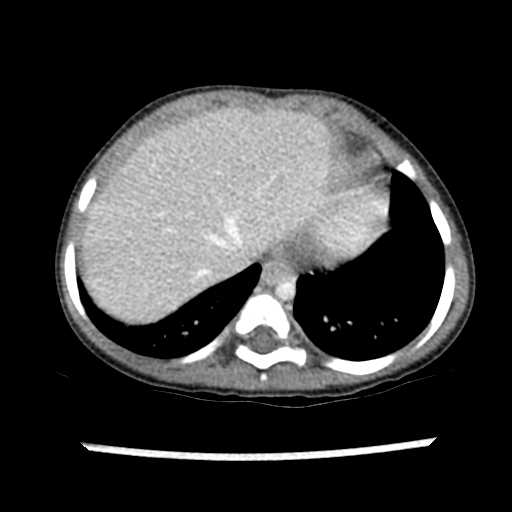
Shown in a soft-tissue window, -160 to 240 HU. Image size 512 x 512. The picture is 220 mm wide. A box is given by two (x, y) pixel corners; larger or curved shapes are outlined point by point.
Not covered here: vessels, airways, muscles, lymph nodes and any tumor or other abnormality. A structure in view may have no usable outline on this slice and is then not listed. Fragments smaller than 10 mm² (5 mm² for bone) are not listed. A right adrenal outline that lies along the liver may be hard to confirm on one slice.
Axial CT image, girl under 2 years old, with intravenous and oral contrast.
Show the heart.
Outline (359, 192) (374, 194) (386, 203) (389, 209) (388, 225) (384, 232) (361, 253) (347, 258) (329, 255) (316, 241) (316, 222) (320, 215) (333, 204).
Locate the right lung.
Outline (254, 264) (259, 267) (259, 277) (238, 311) (209, 342) (181, 356) (154, 357) (120, 345) (93, 323) (80, 297) (83, 289) (93, 304) (113, 320) (125, 326) (146, 326) (173, 314) (206, 290).
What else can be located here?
Spinal canal: (249, 326)-(276, 354)
Left lung: outline (395, 172) (405, 176) (418, 189) (441, 239) (443, 281) (437, 303) (424, 327) (405, 344) (388, 353) (367, 359) (349, 359) (329, 353) (308, 336) (294, 315) (298, 280) (335, 272) (366, 254) (391, 232) (394, 217) (390, 198)
Esophagus: (261, 262)-(288, 284)
Liver: outline (226, 109) (252, 114) (303, 113) (314, 118) (323, 129) (328, 147) (328, 176) (323, 192) (310, 213) (267, 250) (261, 253) (238, 251) (226, 257) (210, 285) (151, 321) (123, 321) (99, 305) (88, 286) (85, 229) (92, 208) (109, 188) (124, 162) (146, 142) (161, 132)
Skeleton: outline (71, 244) (73, 246) (74, 253) (74, 270) (77, 294) (79, 303) (83, 311) (82, 314) (79, 312) (70, 297) (65, 277) (65, 256) (66, 251); (78, 179)-(95, 210); (187, 342)-(215, 360); (236, 294)-(288, 337); outline (241, 346) (260, 355) (265, 355) (285, 347) (293, 350) (303, 350) (305, 352) (305, 360) (301, 365) (288, 359) (281, 360) (267, 367) (261, 368) (241, 358) (237, 354) (236, 351); (329, 357)-(390, 374); (398, 160)-(414, 176); outline (450, 268) (454, 276) (454, 288) (449, 307) (439, 326) (423, 343) (418, 345) (433, 325) (433, 317) (440, 300) (446, 272); (431, 202)-(450, 242)
Outer skin contour: outline (210, 84) (315, 88) (343, 94) (384, 116) (425, 157) (455, 203) (467, 233) (475, 270) (475, 291) (469, 316) (453, 342) (434, 361) (410, 375) (341, 399) (244, 399) (224, 395) (184, 395) (157, 389) (111, 367) (84, 344) (66, 316) (54, 269) (58, 232) (72, 189) (92, 157) (135, 112) (172, 92)